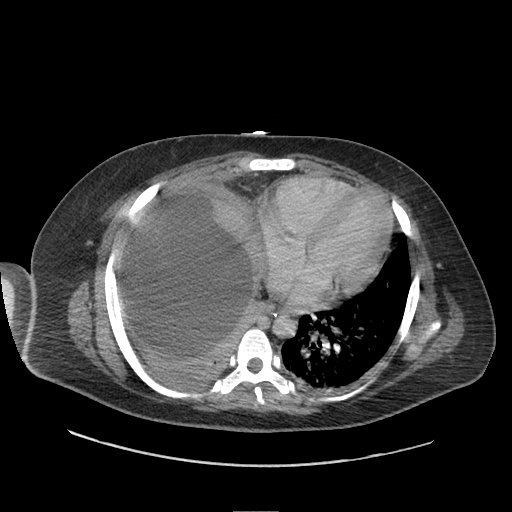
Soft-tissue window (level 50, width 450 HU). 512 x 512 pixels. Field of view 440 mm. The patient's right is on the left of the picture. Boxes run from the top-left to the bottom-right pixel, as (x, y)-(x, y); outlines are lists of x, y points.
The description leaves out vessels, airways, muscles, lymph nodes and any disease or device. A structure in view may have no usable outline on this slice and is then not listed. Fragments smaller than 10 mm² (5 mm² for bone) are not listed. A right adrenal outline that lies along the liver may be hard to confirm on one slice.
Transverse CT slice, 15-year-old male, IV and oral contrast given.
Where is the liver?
Outline (180, 188) (204, 189) (238, 204) (251, 221) (262, 255) (262, 276) (255, 301) (225, 368) (212, 382) (194, 389) (173, 387) (162, 382) (141, 362) (124, 326) (117, 287) (120, 253) (133, 224) (151, 202).
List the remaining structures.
- Spinal canal: (247, 358)-(262, 372)
- Heart: outline (291, 174) (318, 175) (358, 187) (375, 188) (387, 200) (393, 217) (387, 246) (371, 277) (330, 306) (299, 313) (288, 311) (266, 289) (266, 255) (257, 210) (264, 190) (279, 178)
- Esophagus: (264, 303)-(282, 317)
- Left lung: outline (399, 235) (403, 235) (407, 242) (410, 282) (401, 321) (383, 355) (358, 378) (338, 386) (312, 385) (288, 369) (282, 360) (282, 346) (296, 334) (300, 318) (307, 315) (315, 321) (318, 312) (336, 308) (362, 292) (379, 273) with a hole (332, 326) (341, 333) (335, 335) (331, 331) with a hole (313, 329) (326, 335) (331, 342) (337, 342) (340, 352) (332, 351) (323, 357) (318, 349) (314, 349) (308, 358) (304, 358) (300, 349) (307, 344) (308, 333)
- Skeleton: outline (112, 254) (114, 255) (112, 271) (116, 282) (116, 293) (121, 320) (127, 340) (135, 357) (144, 372) (154, 382) (169, 390) (188, 395) (174, 397) (161, 393) (151, 387) (136, 373) (120, 349) (109, 320) (105, 299) (105, 271); outline (156, 184) (159, 185) (155, 195) (140, 210) (138, 210) (135, 213) (133, 220) (127, 214) (128, 210) (141, 193); outline (254, 329) (260, 330) (265, 335) (271, 349) (271, 356) (273, 358) (274, 356) (279, 358) (279, 366) (274, 365) (272, 360) (270, 364) (271, 368) (284, 380) (293, 384) (293, 391) (290, 390) (282, 394) (267, 380) (256, 383) (241, 381) (225, 394) (219, 391) (212, 391) (217, 381) (225, 379) (238, 366) (237, 361) (231, 365) (230, 359) (233, 356) (234, 359) (237, 360) (238, 347) (244, 334) with a hole (252, 357) (258, 357) (263, 364) (262, 368) (256, 374) (251, 373) (246, 368) (248, 360); (249, 159)-(293, 169); (254, 387)-(263, 403); outline (360, 388) (361, 389) (355, 393) (343, 399) (327, 399) (349, 394); outline (394, 201) (403, 209) (408, 217) (410, 222) (410, 235) (405, 233) (401, 228) (400, 223) (392, 207) (392, 203); outline (416, 276) (418, 278) (419, 296) (413, 317) (409, 324) (408, 332) (404, 338) (400, 340) (400, 329) (404, 317) (408, 294) (410, 291) (410, 287); (429, 322)-(439, 333)
- Outer skin contour: outline (246, 132) (323, 136) (358, 142) (401, 161) (433, 189) (451, 216) (477, 268) (493, 313) (495, 342) (482, 373) (475, 381) (386, 419) (358, 427) (332, 431) (236, 433) (168, 425) (127, 415) (42, 379) (28, 369) (14, 339) (2, 297) (1, 262) (25, 265) (30, 260) (43, 225) (58, 203) (82, 177) (108, 158) (163, 138)